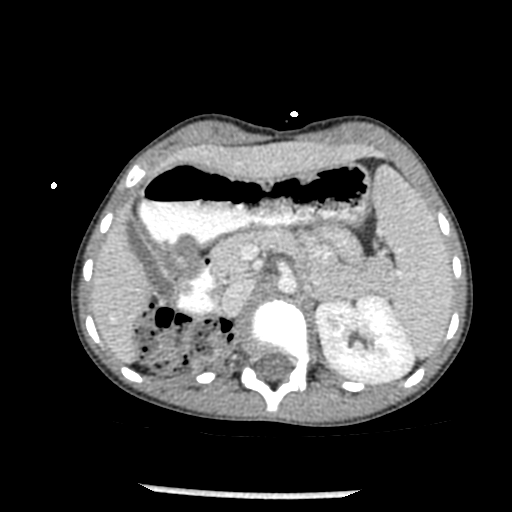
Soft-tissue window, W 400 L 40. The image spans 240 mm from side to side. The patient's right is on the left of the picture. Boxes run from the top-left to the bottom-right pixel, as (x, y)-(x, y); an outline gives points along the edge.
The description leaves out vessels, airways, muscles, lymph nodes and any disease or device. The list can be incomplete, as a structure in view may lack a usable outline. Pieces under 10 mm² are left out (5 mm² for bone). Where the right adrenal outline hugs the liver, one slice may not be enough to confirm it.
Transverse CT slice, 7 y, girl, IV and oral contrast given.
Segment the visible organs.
Liver: outline (126, 204) (126, 234) (143, 270) (151, 297) (137, 314) (131, 330) (134, 356) (130, 362) (117, 356) (105, 342) (95, 323) (91, 307) (91, 284) (96, 260); outline (296, 141) (360, 143) (376, 147) (382, 154) (360, 156) (267, 177) (237, 175) (190, 161) (166, 161) (170, 155) (192, 146) (243, 147)
Gallbladder: outline (130, 216) (137, 231) (155, 260) (175, 283) (174, 293) (171, 297) (167, 299) (161, 298) (152, 287) (146, 270) (128, 231) (128, 219)
Stomach: outline (184, 162) (248, 179) (288, 178) (357, 162) (365, 167) (371, 180) (367, 214) (360, 228) (338, 221) (320, 221) (228, 233) (205, 246) (192, 263) (173, 270) (161, 260) (141, 231) (132, 215) (131, 205) (146, 180) (168, 166)
Large intestine: outline (156, 300) (193, 316) (225, 316) (237, 328) (237, 342) (224, 360) (199, 372) (164, 375) (149, 370) (138, 359) (134, 329) (139, 317)
Duodenum: outline (205, 254) (208, 254) (211, 257) (220, 275) (218, 309) (210, 313) (191, 313) (184, 311) (176, 305) (178, 290) (185, 275)
Pancreas: outline (278, 228) (289, 230) (315, 265) (340, 265) (362, 270) (373, 258) (387, 258) (391, 262) (391, 292) (387, 295) (366, 294) (361, 297) (324, 301) (317, 297) (312, 282) (290, 252) (281, 247) (255, 242) (246, 242) (239, 247) (240, 254) (248, 262) (247, 269) (232, 278) (222, 275) (211, 253) (216, 244) (236, 234)
Spinal canal: outline (266, 351) (282, 352) (291, 359) (290, 367) (277, 378) (270, 379) (267, 377) (258, 365) (257, 359) (259, 355)
Small intestine: outline (317, 224) (335, 224) (349, 230) (365, 251) (365, 263) (362, 266) (358, 266) (347, 263) (313, 261) (298, 237) (296, 230) (303, 226)
Left kidney: outline (370, 296) (382, 298) (388, 303) (415, 358) (403, 376) (386, 383) (363, 383) (336, 372) (326, 361) (316, 324) (315, 313) (319, 303) (356, 302)
Spleen: outline (381, 165) (394, 170) (425, 202) (441, 230) (448, 251) (452, 280) (449, 317) (441, 339) (426, 357) (416, 355) (394, 309) (393, 298) (399, 286) (399, 273) (378, 219) (374, 196) (374, 177)
Bones: (83, 259)-(92, 280); (86, 316)-(99, 342); (100, 213)-(112, 232); (121, 367)-(142, 382); (126, 165)-(145, 186); (196, 372)-(214, 383); outline (274, 300) (292, 304) (301, 312) (305, 321) (308, 360) (305, 369) (305, 388) (289, 391) (279, 401) (277, 408) (270, 411) (267, 409) (265, 398) (258, 391) (244, 384) (242, 374) (248, 367) (258, 380) (275, 392) (289, 381) (289, 376) (296, 367) (298, 359) (294, 355) (278, 345) (263, 342) (255, 337) (252, 331) (255, 312) (260, 306); (342, 381)-(363, 391); (404, 369)-(423, 387); (438, 213)-(449, 234); (446, 313)-(458, 338); (452, 256)-(461, 277)
Skin surface: outline (204, 114) (222, 114) (277, 128) (338, 116) (365, 116) (390, 127) (420, 156) (463, 234) (473, 291) (465, 339) (448, 368) (422, 395) (386, 415) (344, 427) (311, 428) (224, 421) (179, 413) (142, 400) (119, 387) (97, 367) (78, 336) (71, 306) (72, 271) (84, 234) (127, 163) (171, 127)